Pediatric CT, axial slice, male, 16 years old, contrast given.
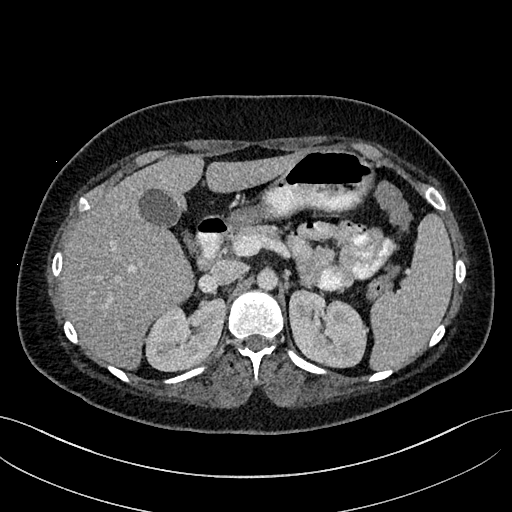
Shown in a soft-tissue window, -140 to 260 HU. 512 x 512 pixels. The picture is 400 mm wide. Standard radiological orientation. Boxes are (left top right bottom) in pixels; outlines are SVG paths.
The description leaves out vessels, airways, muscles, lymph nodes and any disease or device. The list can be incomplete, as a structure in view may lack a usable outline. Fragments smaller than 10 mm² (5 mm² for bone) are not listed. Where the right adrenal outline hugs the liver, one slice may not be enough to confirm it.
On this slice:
Spinal canal: (247 335 265 350)
Liver: outline M176 157H197L203 161L198 180L182 194L186 208L171 193L156 185L145 187L137 196L134 207L145 224L157 230H167L174 236L192 270L194 288L183 303L168 307L148 325L142 339L139 363L128 369L109 363L93 352L66 310L63 299L66 244L80 220L111 188L156 162Z; outline M295 152L302 153L284 171L265 181L244 189L226 193L215 192L208 187L206 170L212 162H243L283 156Z
Gallbladder: (136 187 180 228)
Spleen: outline M427 214L441 218L451 247L452 287L447 306L431 335L417 351L394 367L373 369L369 363L375 345L370 310L382 294H394L399 290L401 281L409 275L418 226Z
Stomach: outline M315 150L355 152L372 166L373 186L356 208L344 212L307 208L281 221L251 223L234 229L229 226L227 217L232 211L253 205L303 154Z
Pancreas: (232 225 279 240)
Duodenum: (195 215 228 271)
Small intestine: outline M343 219L364 224L369 229L380 227L383 235L398 243L399 248L372 277L354 279L350 286L343 289L328 291L315 286H301L293 257L284 241L286 234L307 220L337 225Z
Large intestine: outline M187 228L191 230L197 248L198 256L195 258L190 255L181 236V231Z; outline M390 260L395 265H399L401 267L399 274L393 280L392 289L384 291L373 301H369L366 298V289L368 283L374 278L386 273L383 268Z; outline M381 179L389 181L399 189L402 197L407 202L413 217L412 221L410 222V230L408 235L398 241L395 240L393 236L398 230V227L393 226L390 223L386 212L378 205L373 193L374 187Z
Right kidney: outline M214 299L223 300L224 317L219 338L208 355L198 364L178 371H163L152 366L146 356V342L157 320L167 310L176 306L187 319Z
Left kidney: outline M297 290L319 295L326 306L334 300H339L355 310L365 333V348L358 363L349 367H332L310 359L299 349L293 337L289 313L290 296Z
Bones: (52 253 62 275); (64 322 77 342); (80 198 89 209); (108 366 127 381); outline M196 368L203 369L199 373L180 381H177L175 383H168L166 381Z; (229 292 282 338); outline M271 346L274 347L271 352L268 354L265 353L259 361L256 378L250 357L248 355L241 354L239 349L242 350L247 348L255 353L262 350L265 347L268 348Z; outline M290 351L306 362L318 368H321L324 372L315 373L300 367L290 357L288 353Z; (370 370 391 381); outline M429 188H432L439 194L443 200L445 207L444 209L437 208L428 200L426 197V192Z; outline M439 326H443V335L437 342L430 345L431 337Z; (455 260 465 282)
Skin surface: outline M277 94L338 96L382 108L422 134L455 169L477 207L493 262V314L487 338L477 356L452 379L382 413L336 427L287 435L197 433L150 427L101 411L41 373L28 358L20 339L16 290L22 257L38 209L66 163L101 130L147 106L194 96Z